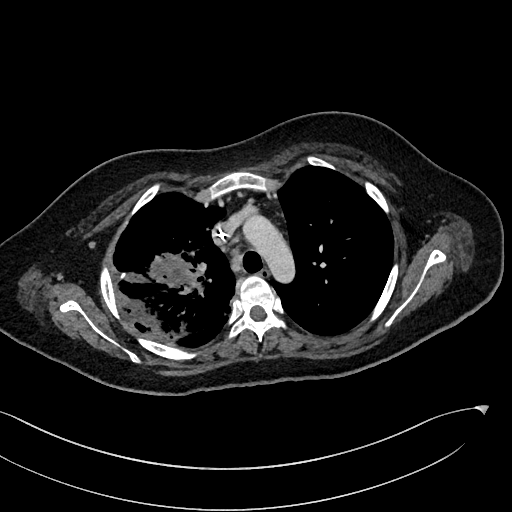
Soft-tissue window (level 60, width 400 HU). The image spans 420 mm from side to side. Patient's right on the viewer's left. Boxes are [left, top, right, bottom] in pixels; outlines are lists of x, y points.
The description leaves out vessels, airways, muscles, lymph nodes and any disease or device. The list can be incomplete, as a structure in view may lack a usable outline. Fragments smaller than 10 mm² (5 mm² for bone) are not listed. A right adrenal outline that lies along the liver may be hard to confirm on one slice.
Axial CT image, boy, 15 years old, contrast given.
On this slice:
- Right lung: outline 170,191 180,192 206,207 217,205 225,208 225,215 211,230 211,238 227,258 235,278 231,310 220,332 197,347 180,345 143,302 120,290 119,283 123,280 154,280 188,294 202,289 200,278 205,273 205,264 193,265 178,253 166,252 154,257 146,277 120,271 113,261 116,244 132,216 157,195
- Vertebral canal: [250, 305, 265, 320]
- Esophagus: [259, 269, 269, 278]
- Left lung: outline 307,166 328,168 360,186 383,211 393,237 391,267 375,304 358,323 329,335 313,333 297,323 282,306 274,287 276,283 287,286 296,277 288,221 278,192 297,170 with a hole 321,243 324,250 320,253 317,247 with a hole 313,261 324,261 327,265 322,269 313,266
- Bone: outline 69,300 76,302 87,318 104,335 111,340 117,342 120,346 134,354 138,360 133,361 125,350 123,350 120,347 116,347 111,341 98,333 79,311 75,309 68,310 66,312 61,311 60,306; outline 104,269 107,270 112,284 115,308 118,316 117,317 112,313 108,307 101,291 101,275; outline 154,186 157,186 157,191 155,194 132,213 134,207 140,198 150,188; outline 140,339 155,342 171,348 175,348 187,354 194,355 190,358 183,359 173,359 164,357 144,347 140,343; outline 241,172 261,177 264,180 263,185 265,188 261,189 253,187 237,187 212,197 212,193 210,190 214,184 230,174; outline 252,276 262,279 268,285 273,298 279,300 282,309 282,311 273,308 271,310 283,323 283,326 272,326 268,328 263,333 261,340 258,338 257,334 249,328 244,328 235,335 230,336 233,326 244,314 244,311 242,310 236,318 230,322 233,304 236,300 240,302 242,301 240,296 241,285 246,279 with a hole 256,304 260,305 268,315 262,322 255,322 249,316 250,308; [308, 157, 333, 168]; outline 367,183 374,186 382,195 387,205 387,211 368,193 366,189; outline 395,266 397,267 397,276 395,279 391,295 384,308 373,319 372,317 375,308 382,295 388,278 390,276 390,273; outline 435,249 439,250 444,254 445,259 443,261 432,264 425,271 423,278 414,294 397,313 392,321 387,325 386,323 394,314 395,311 409,298 417,287 420,282 420,278 424,272 424,268 426,266 428,258
- Body surface (skin): outline 326,111 360,114 387,125 433,162 470,182 491,201 503,229 503,272 495,292 479,309 411,349 355,373 186,395 152,395 105,385 0,332 0,243 28,224 86,172 107,160 141,150 203,149 233,144 286,120